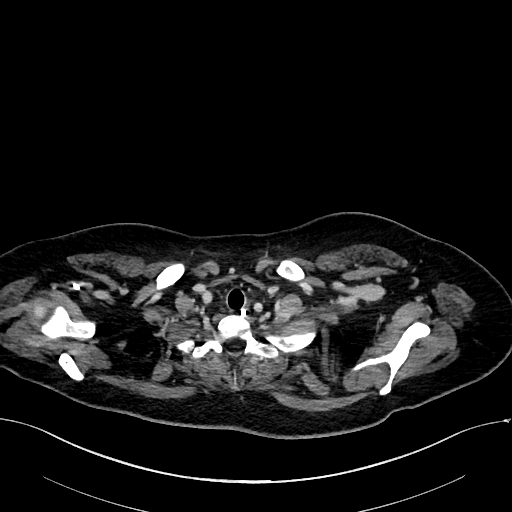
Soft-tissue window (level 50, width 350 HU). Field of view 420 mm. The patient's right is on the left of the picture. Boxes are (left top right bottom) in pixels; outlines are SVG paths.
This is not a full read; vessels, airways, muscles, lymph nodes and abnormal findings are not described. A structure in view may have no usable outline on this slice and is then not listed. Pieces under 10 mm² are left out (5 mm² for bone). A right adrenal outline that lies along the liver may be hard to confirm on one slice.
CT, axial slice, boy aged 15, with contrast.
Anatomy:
Vertebral canal: (224 338 245 352). The esophagus is at outline M240 308H250L254 312L255 321L253 324H251L242 315L234 313L236 310Z. Bone: outline M59 307L65 310L71 321L89 322L93 324V334L90 337L61 335L53 338L45 334L42 331V327L52 318L56 309Z; outline M63 353L67 354L73 360L78 370L83 376L81 379H75L71 377L60 365L59 358Z; (157 264 183 288); (178 340 193 351); outline M211 340L217 341L219 343L221 346V351L217 352L212 347H210L201 356L195 357L192 354L195 348L198 349L206 342Z; (218 316 249 336); outline M248 331L258 343L264 345L271 344V342L267 338L270 336L283 339L288 336L303 335L307 333H312L314 335L310 342L302 348L293 351H284L277 346L275 348L277 354L271 357H267L261 356L250 351H245L247 341L241 336L242 334Z; (277 260 304 280); outline M416 322L425 324L429 328V333L426 336L417 338L411 344L407 357L397 369L392 378L389 391L382 394L380 393V390L386 385L390 378V365L386 361H381L377 363L368 364L357 369H355V367L369 359L379 358L390 353L395 348L404 332Z. Body surface (skin) at outline M336 212H364L398 222L457 248L488 270L511 296L510 356L484 377L422 405L398 411L372 427L309 439H276L233 429H200L147 421L79 403L0 368V255L3 252L34 240L118 222L150 224L195 237H211L275 232Z.